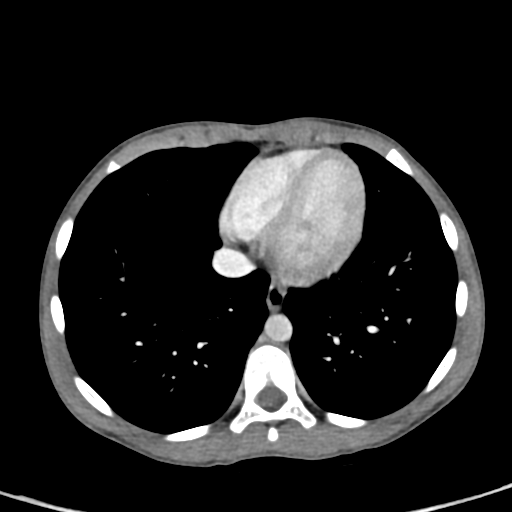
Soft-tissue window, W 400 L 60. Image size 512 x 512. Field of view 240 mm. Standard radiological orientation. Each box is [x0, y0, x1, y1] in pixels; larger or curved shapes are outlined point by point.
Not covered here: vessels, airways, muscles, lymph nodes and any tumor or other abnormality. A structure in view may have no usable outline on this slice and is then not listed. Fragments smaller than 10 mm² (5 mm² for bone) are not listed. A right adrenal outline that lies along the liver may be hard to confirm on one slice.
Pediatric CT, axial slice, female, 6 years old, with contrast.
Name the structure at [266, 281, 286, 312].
Esophagus.
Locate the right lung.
Outline 235,143 250,144 256,151 236,175 219,206 217,236 221,243 211,253 209,263 224,278 242,278 256,270 266,274 269,279 265,294 267,316 247,352 239,384 225,410 208,423 170,433 153,431 123,417 78,372 66,341 66,320 60,299 60,266 78,214 106,177 157,150 209,148.
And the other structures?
- Heart: outline 300,144 326,146 344,153 359,171 364,191 361,229 356,244 335,268 306,285 287,284 275,278 256,251 225,243 219,230 222,207 246,166 268,148
- Spinal canal: [257, 386, 284, 410]
- Left lung: outline 345,144 356,144 375,152 423,191 435,209 457,275 453,302 455,324 445,354 426,383 404,405 368,419 329,411 312,398 292,358 290,342 294,324 284,312 284,301 291,288 328,290 332,279 340,282 341,270 364,237 368,209 366,184 359,165 344,150 with a hole 369,323 381,331 369,334 365,330 with a hole 327,331 342,333 338,346 325,334
- Skeleton: [50, 296, 63, 332]; [55, 220, 72, 257]; outline 76,378 79,378 86,383 106,403 111,412 110,415 103,413 97,409 83,396 75,383; [107, 161, 119, 172]; [167, 426, 207, 441]; outline 265,345 278,348 288,357 294,375 296,395 315,419 314,424 308,428 291,417 252,421 240,432 235,432 230,428 245,401 244,377 249,357 253,351 with a hole 269,379 288,397 287,401 275,412 267,412 253,401 255,395; [268, 428, 277, 441]; [328, 413, 364, 427]; [386, 149, 411, 173]; [427, 348, 455, 390]; [441, 214, 458, 249]; [456, 281, 467, 315]
- Outer skin contour: outline 299,117 350,122 390,138 427,173 457,212 475,255 485,310 481,350 464,387 445,406 400,437 372,449 322,460 263,458 206,469 181,469 138,453 86,426 67,408 54,387 44,359 39,323 40,288 48,246 63,212 78,189 113,149 154,128 193,121 259,124